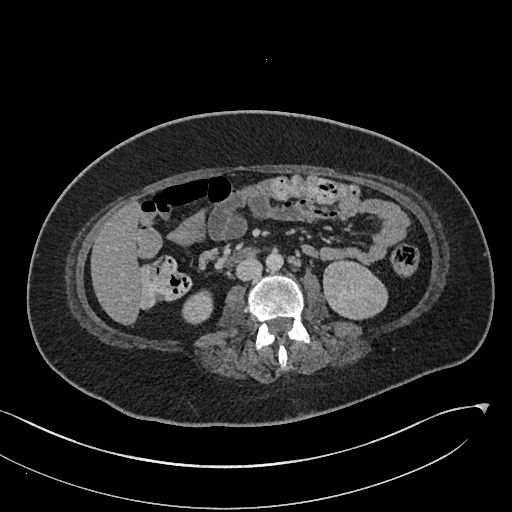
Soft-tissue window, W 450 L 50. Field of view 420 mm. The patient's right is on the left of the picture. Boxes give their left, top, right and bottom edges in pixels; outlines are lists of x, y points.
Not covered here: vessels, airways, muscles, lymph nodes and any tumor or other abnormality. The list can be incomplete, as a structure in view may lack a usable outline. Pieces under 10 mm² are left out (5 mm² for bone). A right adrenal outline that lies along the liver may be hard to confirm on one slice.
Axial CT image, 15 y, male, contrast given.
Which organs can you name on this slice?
Liver, duodenum, small intestine, large intestine, right kidney and left kidney.
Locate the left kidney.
Outline (339, 260) (350, 260) (361, 264) (382, 282) (387, 290) (387, 300) (379, 313) (364, 319) (350, 319) (331, 307) (323, 289) (323, 273) (330, 263).
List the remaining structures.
- Liver: outline (132, 201) (137, 202) (138, 206) (135, 249) (142, 283) (139, 309) (134, 321) (130, 324) (120, 324) (108, 315) (96, 297) (91, 275) (91, 254) (96, 238) (106, 222) (121, 207)
- Duodenum: outline (247, 246) (256, 246) (261, 248) (262, 250) (254, 257) (242, 258) (231, 267) (225, 266) (227, 258) (232, 253)
- Small intestine: outline (216, 175) (225, 176) (238, 190) (254, 183) (249, 189) (252, 194) (279, 202) (306, 197) (331, 208) (352, 195) (361, 200) (368, 197) (382, 199) (396, 203) (411, 223) (406, 229) (406, 237) (391, 245) (387, 254) (371, 265) (355, 258) (320, 260) (303, 252) (301, 244) (315, 248) (352, 245) (365, 251) (372, 242) (372, 236) (381, 229) (381, 220) (367, 212) (346, 220) (258, 220) (246, 203) (238, 210) (247, 222) (247, 230) (241, 237) (205, 239) (197, 243) (195, 225) (200, 210) (208, 202) (205, 197) (174, 207) (166, 221) (156, 214) (150, 225) (161, 234) (163, 244) (153, 257) (138, 257) (136, 229) (139, 203) (171, 184)
- Large intestine: outline (163, 254) (170, 255) (174, 258) (177, 264) (177, 270) (190, 277) (192, 283) (191, 286) (183, 295) (174, 300) (155, 304) (147, 309) (142, 308) (141, 296) (143, 279) (141, 267) (146, 263) (154, 262); outline (197, 212) (199, 212) (199, 214) (195, 221) (193, 230) (194, 239) (191, 245) (188, 247) (184, 247) (166, 237) (168, 233) (172, 231) (186, 218); outline (294, 174) (298, 174) (304, 178) (311, 175) (340, 183) (355, 184) (360, 189) (360, 196) (351, 194) (341, 198) (332, 205) (326, 205) (307, 196) (279, 200) (251, 191) (256, 184) (268, 178) (279, 176) (290, 177); outline (403, 242) (410, 242) (414, 244) (419, 251) (419, 262) (416, 269) (409, 277) (405, 278) (395, 273) (388, 258) (390, 251) (396, 245)
- Right kidney: outline (201, 288) (208, 288) (211, 291) (213, 298) (213, 309) (207, 319) (199, 324) (193, 325) (184, 320) (181, 315) (181, 309) (186, 299)
- Skeleton: outline (274, 276) (288, 278) (296, 284) (303, 304) (300, 312) (300, 322) (307, 333) (308, 342) (292, 339) (288, 335) (288, 332) (293, 327) (295, 319) (293, 317) (277, 314) (274, 317) (261, 321) (250, 310) (249, 298) (252, 290) (264, 278); outline (264, 323) (267, 326) (268, 332) (274, 337) (274, 339) (271, 343) (262, 345) (258, 348) (256, 343) (258, 330) (260, 326); left=278, top=346, right=287, bottom=365
- Outer skin contour: outline (230, 110) (291, 112) (350, 124) (400, 142) (442, 169) (471, 205) (491, 259) (495, 282) (493, 312) (478, 349) (457, 365) (428, 373) (347, 407) (298, 421) (257, 427) (184, 427) (139, 419) (84, 393) (61, 377) (46, 362) (36, 345) (26, 306) (32, 254) (54, 203) (89, 164) (128, 138) (179, 118)